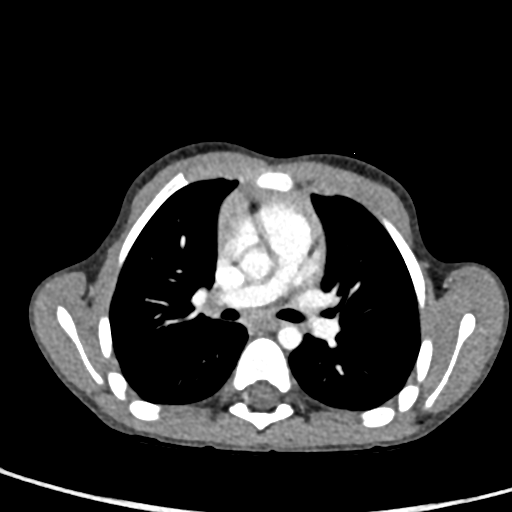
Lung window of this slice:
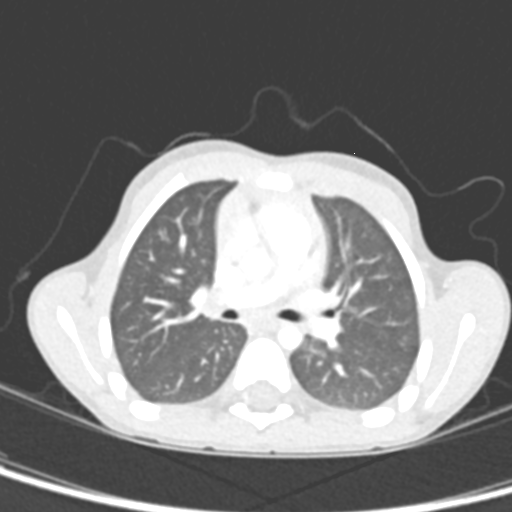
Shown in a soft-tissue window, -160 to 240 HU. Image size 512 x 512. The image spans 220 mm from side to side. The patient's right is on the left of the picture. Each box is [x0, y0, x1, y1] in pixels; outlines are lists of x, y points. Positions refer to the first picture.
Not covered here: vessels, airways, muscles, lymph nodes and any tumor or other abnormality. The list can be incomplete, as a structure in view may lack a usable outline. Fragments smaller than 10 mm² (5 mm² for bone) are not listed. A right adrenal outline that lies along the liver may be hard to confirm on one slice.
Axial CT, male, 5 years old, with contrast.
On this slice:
- Spinal canal: [249, 381, 277, 409]
- Right lung: outline 209,180 226,180 234,185 223,196 215,213 212,281 208,285 200,285 193,292 189,298 192,309 187,314 164,317 152,331 167,329 172,324 189,322 203,315 210,320 239,324 247,337 233,368 212,393 184,403 149,401 130,384 122,370 112,338 110,308 126,259 152,217 179,190 with a hole 146,296 164,299 172,306 165,308 145,302
- Left lung: [281, 310, 302, 321]; outline 314,195 342,196 366,209 397,248 413,286 419,323 417,356 402,387 369,409 334,407 313,398 300,386 290,368 290,354 306,335 323,341 332,349 337,346 336,336 341,330 338,313 331,317 323,315 325,310 335,308 343,297 335,287 328,291 322,287 327,237 312,202
- Heart: outline 270,202 287,204 315,224 324,243 323,266 314,285 300,299 241,307 229,298 220,281 220,246 227,232 239,220 251,215 258,206
- Thymus: outline 246,184 253,184 263,190 279,193 288,193 308,188 309,203 318,222 316,223 296,207 285,201 266,197 253,197 248,202 243,215 234,221 227,228 221,238 218,239 219,216 224,201 236,189
- Esophagus: [254, 318, 277, 331]
- Skeleton: outline 59,306 62,307 69,314 74,324 83,351 90,365 101,378 101,383 98,383 93,378 87,369 76,344 58,321 57,310; [98, 318, 111, 357]; [108, 373, 126, 399]; outline 180,173 187,183 172,192 154,211 142,227 122,261 120,262 119,256 122,246 134,224 160,191; [130, 400, 159, 420]; outline 237,403 244,404 247,410 251,413 270,414 273,413 281,404 288,405 292,412 288,416 270,422 260,429 250,421 241,418 230,411 230,408; [234, 338, 289, 392]; [257, 172, 291, 191]; [362, 407, 394, 427]; outline 384,221 390,223 402,237 419,266 424,281 424,301 422,306 418,299 414,283 406,262 386,227; [399, 385, 418, 411]; [417, 340, 432, 381]; outline 467,313 471,314 474,317 474,328 462,342 446,382 431,405 427,407 427,399 439,385 450,365 454,351 456,349 460,323 462,318
- Outer skin contour: outline 211,141 236,144 277,156 336,154 370,164 405,190 415,210 421,235 434,254 450,261 483,266 502,282 510,292 510,331 487,375 462,406 424,436 396,448 345,455 238,455 179,449 120,433 103,422 70,391 47,362 33,335 30,303 36,289 49,276 96,248 114,223 129,188 146,168 178,148